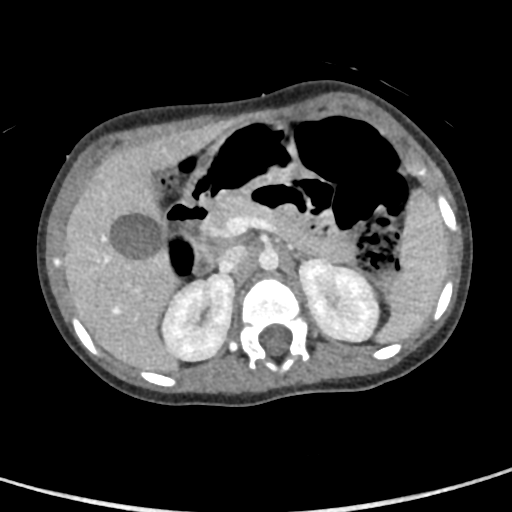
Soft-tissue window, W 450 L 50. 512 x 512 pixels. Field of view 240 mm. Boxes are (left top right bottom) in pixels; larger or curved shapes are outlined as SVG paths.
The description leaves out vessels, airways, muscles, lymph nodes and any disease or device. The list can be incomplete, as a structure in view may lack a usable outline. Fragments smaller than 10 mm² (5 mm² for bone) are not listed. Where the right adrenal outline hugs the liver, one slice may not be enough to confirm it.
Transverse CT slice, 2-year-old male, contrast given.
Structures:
[{"structure": "liver", "location": ["outline M232 121L237 123L203 145L169 163L153 164L147 168L149 197L158 217L142 209H127L107 223L105 241L117 256L143 263L165 252L167 267L175 282L158 329L164 347L177 363V369L156 371L126 363L96 340L72 300L65 269V239L71 213L93 174L116 149Z"]},
{"structure": "gallbladder", "location": ["(106 210 164 261)"]},
{"structure": "large bowel", "location": ["outline M204 148L209 149L199 167L183 185L179 197L173 200L163 211H160L149 190L147 180L148 169L152 166L173 164L185 155Z", "(166 232 196 288)", "outline M336 111L359 114L383 129L401 156L411 187L399 253L401 270L389 287L386 305L367 278L348 264L354 243L352 235L339 230L334 223V185L295 165L294 144L278 121Z"]},
{"structure": "right kidney", "location": ["outline M214 274L228 276L234 284L227 335L213 356L198 361L180 359L173 355L164 343L160 330L162 317L172 298L186 285Z"]},
{"structure": "duodenum", "location": ["outline M180 199L191 204H213L208 216V233L209 246L215 260V268L213 271L203 276L195 271L196 249L192 238L184 231L170 233L164 224V217L168 208Z"]},
{"structure": "stomach", "location": ["outline M249 120L273 122L287 133L293 149L292 165L277 175L256 181L216 201L194 203L186 200L182 195L184 187L202 166L214 142Z"]},
{"structure": "pancreas", "location": ["outline M230 196L241 197L278 214L318 240L331 243L348 242L351 245V253L348 259L340 263L304 253L288 242L274 225L258 217L235 215L228 218L221 227L213 225L210 222L212 209L219 201Z"]},
{"structure": "small bowel", "location": ["outline M292 167L333 186L331 218L335 228L340 232L348 233L351 241L319 239L285 216L241 195L242 191L253 184L278 176Z"]},
{"structure": "vertebral canal", "location": ["(259 325 291 355)"]},
{"structure": "left kidney", "location": ["outline M316 258L357 272L372 288L377 299L379 316L374 331L364 341L336 339L324 331L312 316L300 282L299 268L305 261Z"]},
{"structure": "spleen", "location": ["outline M417 189L429 195L441 216L447 252L445 273L435 302L423 322L403 339L379 343L376 337L391 316L389 291L403 269L401 251L408 222V206L412 193Z"]},
{"structure": "bone", "location": ["(73 319 96 353)", "(141 372 174 386)", "outline M264 279L278 281L294 295L298 304V312L295 317L300 318L306 324L304 342L308 355L306 360L300 354L293 355L290 351L292 331L282 323H270L261 330L257 337L265 356L254 361L255 367H250V356L242 347L240 339L243 329L251 325L242 318L243 301L248 292Z", "(374 344 400 359)", "(434 282 451 319)", "(439 197 455 229)"]},
{"structure": "body surface (skin)", "location": ["outline M310 80L348 82L384 98L429 137L455 173L469 214L473 259L465 303L451 334L426 361L408 373L360 391L315 392L257 405L220 407L154 403L113 387L65 341L50 314L38 276V224L52 183L66 157L93 128L126 112L170 104L240 100Z"]}]